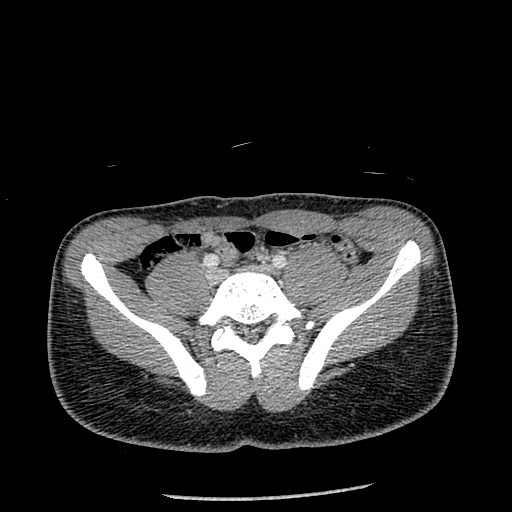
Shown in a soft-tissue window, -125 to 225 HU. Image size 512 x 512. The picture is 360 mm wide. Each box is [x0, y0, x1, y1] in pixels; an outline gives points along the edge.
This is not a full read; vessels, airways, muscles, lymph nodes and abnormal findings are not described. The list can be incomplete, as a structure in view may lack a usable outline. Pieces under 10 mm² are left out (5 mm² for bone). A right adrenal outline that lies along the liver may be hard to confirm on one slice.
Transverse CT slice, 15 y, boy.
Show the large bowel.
Outline 230,230 249,230 256,235 257,241 249,251 241,255 235,262 225,265 218,258 214,248 220,235; outline 268,229 280,230 294,234 314,232 317,234 317,237 312,240 303,241 286,247 269,247 265,246 262,243 263,234; outline 335,234 343,234 351,240 355,248 356,254 355,259 353,261 345,260 332,245 330,238.
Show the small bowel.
Outline 186,231 214,233 215,239 210,248 187,249 174,252 165,257 151,269 142,269 138,265 138,254 148,243 166,234.
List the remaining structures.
Bone: outline 87,254 94,256 101,265 112,291 134,315 159,324 179,340 203,371 205,391 201,395 196,395 190,390 161,344 149,332 124,315 86,279 82,272 82,261; outline 244,272 264,274 270,277 299,315 290,319 282,319 274,312 252,323 245,323 223,315 213,324 202,323 200,319 210,306 222,283 229,277; outline 276,324 288,326 293,332 293,336 288,343 274,343 270,346 260,359 260,371 255,376 252,375 249,362 237,351 227,347 216,350 212,345 212,336 214,333 218,329 223,330 226,327 229,327 243,342 250,345 255,345 261,342 266,337 268,331; outline 409,242 415,243 419,250 418,262 339,333 327,352 312,385 307,389 301,388 299,377 302,363 321,330 335,314 347,308 358,306 373,297 384,284 401,249
Body surface (skin): outline 276,192 398,200 419,209 433,222 445,249 457,316 455,362 449,383 435,406 399,429 346,445 293,449 241,447 215,454 129,445 98,435 74,420 61,405 52,385 46,343 52,269 58,248 68,231 84,218 105,210 163,204 197,196 257,196